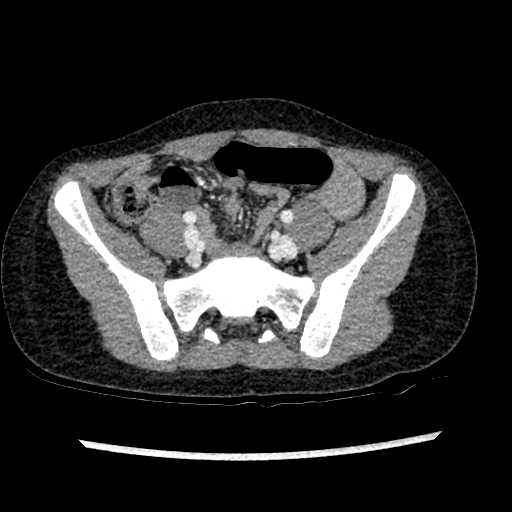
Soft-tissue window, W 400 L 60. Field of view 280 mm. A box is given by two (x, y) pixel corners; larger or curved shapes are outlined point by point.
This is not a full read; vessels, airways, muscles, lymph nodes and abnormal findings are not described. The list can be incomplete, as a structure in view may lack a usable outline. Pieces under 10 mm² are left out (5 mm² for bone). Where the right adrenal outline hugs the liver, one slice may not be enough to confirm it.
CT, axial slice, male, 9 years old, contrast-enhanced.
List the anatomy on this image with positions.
- Large intestine: (102, 179)-(149, 226); outline (233, 138) (245, 138) (264, 146) (317, 147) (330, 156) (333, 170) (323, 183) (305, 186) (263, 183) (224, 176) (214, 168) (212, 154); 18.4 cm²
- Small intestine: outline (151, 158) (153, 165) (147, 172) (151, 176) (158, 176) (170, 163) (186, 170) (197, 180) (203, 191) (199, 201) (226, 243) (242, 242) (251, 237) (257, 215) (270, 198) (240, 189) (240, 211) (236, 217) (228, 218) (222, 210) (230, 194) (222, 185) (225, 180) (237, 179) (282, 187) (288, 189) (291, 195) (271, 222) (258, 251) (249, 255) (209, 256) (198, 219) (192, 210) (180, 211) (153, 201) (138, 183) (118, 177) (134, 164); (188, 150)-(212, 161); (313, 155)-(365, 221); 24.0 cm²
- Bones: outline (70, 181) (77, 183) (94, 231) (108, 251) (124, 267) (154, 282) (162, 311) (177, 341) (177, 351) (173, 357) (159, 360) (150, 354) (127, 292) (100, 253) (86, 242) (87, 240) (56, 208) (56, 193); outline (224, 257) (256, 257) (292, 276) (310, 278) (314, 291) (303, 306) (297, 325) (288, 329) (265, 305) (259, 306) (251, 316) (235, 317) (225, 316) (215, 306) (210, 306) (199, 315) (191, 329) (182, 330) (163, 293) (164, 283) (195, 274); (204, 328)-(218, 343); (259, 330)-(274, 342); outline (395, 174) (405, 174) (415, 186) (409, 207) (360, 267) (348, 290) (339, 325) (327, 353) (320, 357) (312, 357) (302, 351) (300, 340) (305, 323) (316, 306) (321, 283) (330, 274) (348, 264) (367, 243) (382, 216)
- Skin surface: outline (258, 97) (303, 104) (363, 132) (403, 144) (423, 155) (445, 177) (467, 215) (477, 260) (473, 306) (456, 345) (424, 369) (392, 377) (368, 388) (326, 395) (230, 399) (148, 395) (69, 381) (46, 373) (33, 364) (16, 342) (1, 299) (0, 255) (1, 238) (24, 194) (42, 169) (65, 152) (118, 138) (183, 108) (210, 101)